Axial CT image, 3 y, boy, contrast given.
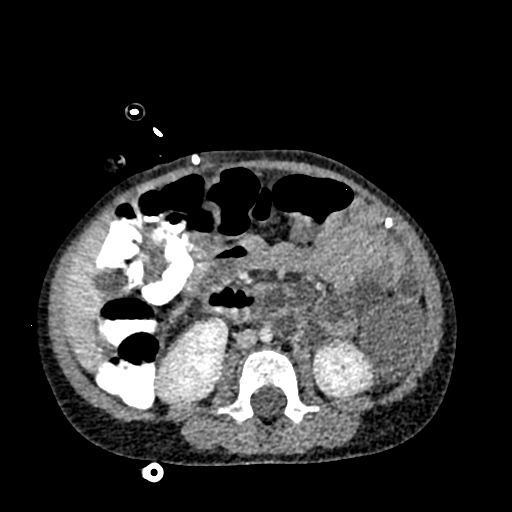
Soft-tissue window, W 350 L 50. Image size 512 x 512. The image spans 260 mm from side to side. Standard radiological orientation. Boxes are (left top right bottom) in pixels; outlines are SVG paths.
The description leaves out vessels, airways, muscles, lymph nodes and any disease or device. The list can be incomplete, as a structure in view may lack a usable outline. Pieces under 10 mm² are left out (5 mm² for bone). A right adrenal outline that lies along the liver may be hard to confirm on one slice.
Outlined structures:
The liver is at outline M107 212L111 214V223L90 273L91 284L99 296L95 332L102 359L96 368L89 370L78 360L66 334L62 309L63 285L76 245Z. The gallbladder is at (91 266 129 297). Duodenum: (199 282 258 325). Small bowel at outline M224 166H250L266 183L296 172L323 174L360 192L380 207L403 232L419 273L421 298L394 295L380 299L363 316L355 341L327 338L313 349H308L274 335L265 327L250 325L260 306V295L254 286L299 278L322 294L329 291L328 287L317 277L304 272L253 269L203 293L178 328L167 336L156 307L128 289L130 275L124 266H94L110 234L115 205L128 196L153 187H157L161 201L170 212L185 216L188 230L199 235L212 232L216 228V215L205 199L207 184L211 175Z. Large bowel: outline M126 292L138 295L153 306L164 340L163 355L154 380V403L148 410H138L121 402L91 377L104 358L97 332L100 301Z; (160 170 214 233); outline M398 296L416 298L423 304L425 327L421 349L415 362L399 382L387 385L357 340L364 317L371 308L381 300Z. Right kidney: outline M206 317H218L227 326L221 371L215 385L205 397L197 401L183 404L161 401L156 394L155 382L166 351L184 329Z. The left kidney is at outline M326 340H343L355 344L370 360L379 381L371 389L357 395L342 399L329 398L316 383L312 367L316 348Z. The bone is at outline M264 350L280 354L288 360L295 375L299 401L307 407H317L316 411L305 412L301 419L295 422L284 412L287 405V397L284 391L273 383H264L256 388L249 397V404L253 412L250 417L239 421L228 412H218L220 408H228L238 399L240 378L248 357Z. Body surface (skin) at outline M257 149H294L330 158L379 187L419 224L439 255L453 295L456 343L449 383L439 407L421 430L406 441L378 453L319 463L178 465L151 473L137 462L89 441L74 428L58 405L37 347L36 312L42 281L52 256L74 224L121 177L199 152Z.